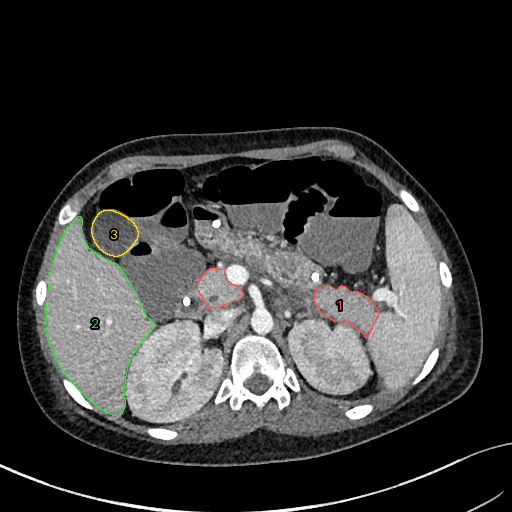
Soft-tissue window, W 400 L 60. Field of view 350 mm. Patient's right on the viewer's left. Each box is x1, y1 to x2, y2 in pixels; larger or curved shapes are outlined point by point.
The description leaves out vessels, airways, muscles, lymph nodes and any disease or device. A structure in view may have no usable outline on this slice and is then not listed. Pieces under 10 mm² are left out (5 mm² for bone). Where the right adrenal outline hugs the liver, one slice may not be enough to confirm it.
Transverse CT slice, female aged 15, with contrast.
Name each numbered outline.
1: pancreas
2: liver
3: gallbladder
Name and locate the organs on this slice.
- Liver: outline [77, 216, 82, 219, 81, 230, 88, 247, 120, 267, 143, 311, 155, 324, 128, 364, 124, 384, 125, 406, 118, 416, 97, 407, 73, 384, 59, 366, 46, 334, 46, 302, 52, 263, 62, 235]; about 59.4 cm² on this slice
- Gallbladder: x1=91 y1=210 x2=138 y2=256; about 7.8 cm² on this slice
- Large intestine: outline [170, 167, 182, 171, 187, 179, 182, 199, 188, 212, 188, 231, 182, 243, 200, 251, 206, 259, 206, 267, 195, 288, 177, 299, 171, 318, 160, 323, 148, 315, 118, 261, 137, 242, 140, 230, 128, 215, 111, 208, 100, 210, 98, 193, 112, 180, 131, 172]; outline [307, 155, 347, 162, 367, 185, 374, 186, 381, 194, 383, 204, 379, 228, 367, 270, 352, 274, 338, 266, 325, 267, 301, 248, 299, 240, 309, 222, 321, 215, 329, 203, 315, 185, 289, 200, 281, 217, 280, 231, 276, 234, 237, 229, 231, 224, 223, 206, 202, 197, 201, 182, 209, 174, 227, 166, 254, 166, 269, 160]; about 102.3 cm² on this slice
- Right kidney: outline [182, 320, 191, 320, 198, 326, 200, 348, 217, 348, 222, 352, 221, 376, 207, 402, 188, 417, 172, 422, 146, 421, 133, 413, 126, 399, 130, 364, 153, 332]; about 34.5 cm² on this slice
- Duodenum: x1=174 y1=291 x2=207 y2=319; about 3.2 cm² on this slice
- Small intestine: outline [311, 187, 317, 188, 327, 202, 324, 210, 305, 224, 297, 240, 302, 252, 324, 269, 322, 283, 313, 290, 286, 287, 253, 259, 203, 247, 196, 239, 192, 208, 195, 204, 201, 204, 219, 209, 234, 233, 279, 248, 282, 219, 289, 202]; about 27.6 cm² on this slice
- Pancreas: x1=197 y1=268 x2=243 y2=308; outline [324, 285, 330, 285, 335, 289, 341, 285, 345, 286, 352, 292, 358, 291, 362, 293, 374, 303, 379, 313, 367, 337, 350, 323, 334, 321, 319, 311, 314, 301, 314, 294, 319, 287]; about 15.5 cm² on this slice
- Spinal canal: x1=243 y1=374 x2=272 y2=392
- Left kidney: outline [311, 319, 322, 320, 332, 330, 337, 324, 346, 323, 357, 334, 369, 362, 369, 375, 356, 390, 344, 394, 320, 391, 313, 387, 299, 370, 288, 347, 287, 336, 296, 324]; about 22.0 cm² on this slice
- Spleen: outline [393, 204, 401, 204, 412, 214, 431, 245, 440, 275, 441, 309, 435, 339, 426, 359, 407, 382, 388, 391, 373, 363, 368, 339, 379, 315, 383, 311, 393, 311, 398, 304, 385, 249, 386, 212]; about 40.8 cm² on this slice
- Skeleton: x1=36 y1=281 x2=46 y2=304; x1=59 y1=206 x2=75 y2=224; outline [65, 380, 70, 382, 79, 391, 83, 398, 91, 406, 91, 408, 80, 404, 71, 396, 64, 385]; x1=148 y1=428 x2=176 y2=439; outline [247, 336, 263, 337, 270, 341, 279, 353, 284, 365, 283, 370, 286, 373, 290, 369, 296, 377, 299, 385, 297, 391, 285, 382, 283, 383, 289, 394, 289, 402, 282, 408, 279, 407, 278, 401, 274, 397, 270, 397, 260, 406, 248, 398, 241, 403, 238, 409, 232, 408, 230, 396, 219, 403, 215, 402, 223, 381, 228, 379, 233, 382, 231, 365, 234, 348, 239, 341] with a hole [252, 372, 264, 373, 273, 380, 273, 385, 261, 396, 251, 393, 242, 385, 242, 382]; x1=346 y1=405 x2=371 y2=419; outline [402, 191, 407, 192, 415, 200, 418, 205, 418, 209, 416, 211, 410, 209, 405, 204, 400, 195]; outline [435, 349, 437, 349, 438, 355, 432, 368, 419, 381, 414, 383, 416, 378, 421, 373, 424, 364, 430, 354]; x1=439 y1=262 x2=451 y2=286
- Outer skin contour: outline [299, 126, 343, 128, 376, 142, 427, 191, 449, 220, 473, 274, 483, 327, 481, 360, 468, 389, 444, 407, 361, 445, 313, 459, 261, 465, 194, 467, 140, 461, 94, 447, 54, 424, 34, 398, 24, 373, 18, 345, 16, 306, 20, 276, 32, 238, 65, 185, 95, 157, 131, 140, 164, 134, 244, 133]